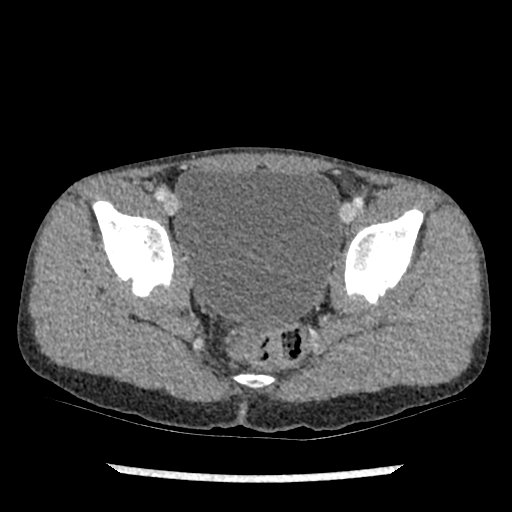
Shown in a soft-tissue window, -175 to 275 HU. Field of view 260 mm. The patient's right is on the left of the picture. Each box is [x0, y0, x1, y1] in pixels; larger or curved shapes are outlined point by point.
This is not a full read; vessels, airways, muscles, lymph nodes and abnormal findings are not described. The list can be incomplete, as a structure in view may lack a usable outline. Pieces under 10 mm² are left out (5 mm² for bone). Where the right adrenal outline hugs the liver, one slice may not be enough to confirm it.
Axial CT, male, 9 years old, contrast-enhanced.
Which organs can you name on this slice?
Urinary bladder and rectum.
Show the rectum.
Outline 294,323 301,324 304,327 307,335 307,348 298,361 287,367 273,370 256,367 234,359 227,352 226,337 235,328 267,328; about 7.9 cm² on this slice.
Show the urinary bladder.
Outline 193,168 311,171 321,174 334,185 339,196 341,240 315,301 304,313 283,323 254,325 230,319 202,299 175,232 178,212 176,182 183,172; about 56.1 cm² on this slice.
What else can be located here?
- Skeleton: outline 99,200 109,202 122,214 145,217 163,227 173,258 173,271 167,286 158,284 148,295 139,296 132,291 131,278 123,280 118,276 104,249 93,208; [234, 374, 273, 387]; outline 413,209 420,211 423,216 409,263 399,280 393,287 388,287 375,303 370,303 361,294 349,295 345,289 344,273 346,255 352,240 364,228 396,220
- Outer skin contour: outline 247,146 311,151 407,174 434,184 454,199 469,218 481,243 490,301 487,355 480,372 468,386 434,403 335,430 273,433 246,429 202,430 162,425 92,405 70,395 29,366 18,342 20,295 32,240 57,197 77,180 100,170 175,154